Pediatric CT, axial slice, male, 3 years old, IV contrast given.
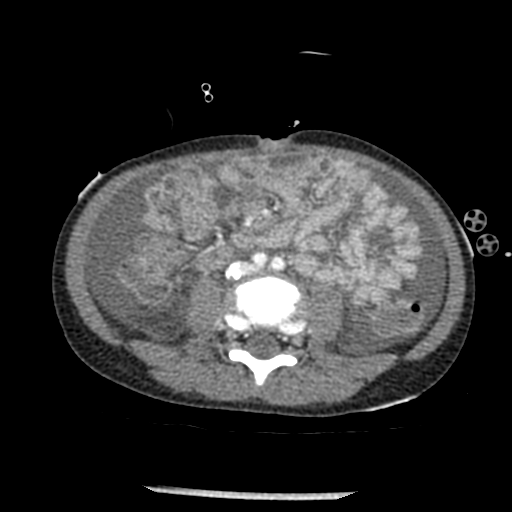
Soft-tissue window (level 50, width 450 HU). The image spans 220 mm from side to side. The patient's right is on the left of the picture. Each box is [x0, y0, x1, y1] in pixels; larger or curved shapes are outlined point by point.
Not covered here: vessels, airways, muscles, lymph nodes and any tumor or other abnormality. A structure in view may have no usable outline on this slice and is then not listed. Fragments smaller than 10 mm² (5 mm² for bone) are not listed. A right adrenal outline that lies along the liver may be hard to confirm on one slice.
Anatomy:
Small intestine: outline 321,155 370,170 371,178 388,194 385,203 389,206 398,202 402,204 407,209 403,219 412,220 419,228 422,255 415,260 415,276 404,278 399,289 389,288 377,303 369,300 364,304 352,303 351,291 299,274 293,261 300,250 293,242 282,247 239,248 224,266 213,271 200,271 198,260 220,248 234,232 249,227 253,222 249,215 218,219 206,237 192,241 185,239 181,229 172,234 153,229 141,220 147,211 145,189 183,165 195,164 214,176 217,167 227,162 262,159 272,166 279,166; [180, 250, 189, 263]. Large intestine at outline 145,231 162,232 172,236 181,250 179,259 171,268 169,293 161,301 153,304 142,302 120,282 117,275 118,266 135,252 138,237; [371, 294, 422, 337]. Bones at outline 272,277 285,280 297,288 300,296 294,304 295,311 288,319 292,323 303,322 302,329 296,333 286,333 277,325 250,323 248,327 242,330 230,326 225,318 227,314 248,318 243,311 238,311 236,307 236,288 240,284 253,279; outline 232,349 244,350 259,360 268,360 280,354 289,354 296,359 296,362 291,366 280,365 274,368 268,373 263,382 259,385 256,383 254,373 246,364 240,361 234,361 230,359 229,352. The skin surface is at outline 303,130 347,134 385,150 421,175 454,210 475,225 477,251 473,311 462,347 446,372 420,395 397,405 334,417 292,417 169,403 119,385 89,367 64,335 52,291 56,243 84,188 98,175 122,162 178,142 228,134 275,137.